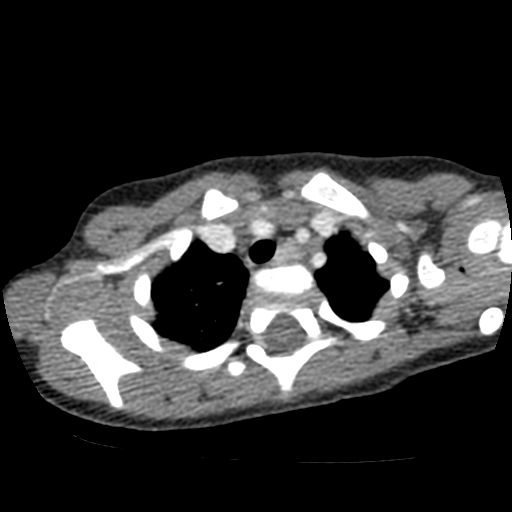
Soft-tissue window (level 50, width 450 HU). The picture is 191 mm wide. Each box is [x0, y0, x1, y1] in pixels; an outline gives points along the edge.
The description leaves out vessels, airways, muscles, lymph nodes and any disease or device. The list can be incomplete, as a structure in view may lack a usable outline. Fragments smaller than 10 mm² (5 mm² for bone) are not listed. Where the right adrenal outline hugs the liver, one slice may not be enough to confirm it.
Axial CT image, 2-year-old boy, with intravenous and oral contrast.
Structures:
Right lung: outline 196,242 215,254 236,257 247,272 235,324 223,340 205,348 161,333 156,327 161,312 152,296 154,284
Spinal canal: outline 279,314 292,315 299,321 301,325 301,341 299,345 292,351 279,352 270,348 266,343 265,329 271,319
Esophagus: [270, 238, 305, 266]
Left lung: outline 341,233 346,233 362,252 370,256 375,273 387,282 387,288 374,303 368,317 362,320 350,320 340,316 333,309 316,279 317,272 328,262 326,243
Bones: outline 88,319 93,321 97,331 106,342 124,359 132,362 140,369 125,373 118,378 117,388 122,401 120,407 112,405 104,389 81,357 65,348 62,344 63,330 74,322; [130, 315, 162, 351]; [134, 274, 150, 305]; [168, 230, 190, 259]; outline 227,343 235,343 236,346 232,349 226,358 215,367 195,370 190,369 183,364 185,358 188,356 209,352; [202, 189, 237, 216]; [228, 361, 244, 375]; outline 297,307 311,310 319,328 319,338 321,340 332,338 334,341 314,352 297,371 290,388 284,390 278,378 247,353 247,347 251,344 256,344 271,358 291,356 308,344 312,339 308,336 308,333 299,321 290,313 290,311; [250, 305, 287, 333]; outline 293,266 302,268 309,274 311,278 311,286 300,293 286,294 282,292 276,293 273,291 265,291 255,282 254,276 260,271 280,271 284,268; outline 321,172 326,174 336,183 351,193 364,207 367,215 365,217 348,215 341,211 328,207 321,196 316,192 309,189 303,189 303,187 316,174; outline 324,300 326,301 332,312 338,318 345,322 363,323 371,320 379,320 384,323 384,327 376,337 368,340 358,339 346,328 323,318 319,314 320,305; [368, 242, 387, 263]; [391, 272, 408, 295]; [418, 255, 444, 288]; outline 487,220 496,221 502,227 504,227 508,223 509,239 511,246 511,257 509,263 502,261 497,254 500,251 500,235 498,236 495,247 485,253 476,253 468,247 468,238 472,230 478,224; [479, 307, 502, 331]
Skin surface: outline 291,151 424,155 456,162 493,179 510,202 510,207 506,206 511,228 511,282 506,305 510,304 510,310 493,343 478,355 428,371 377,394 209,428 165,431 118,428 82,419 50,402 37,387 20,354 1,308 1,302 4,302 1,287 59,248 90,203 110,188 214,158